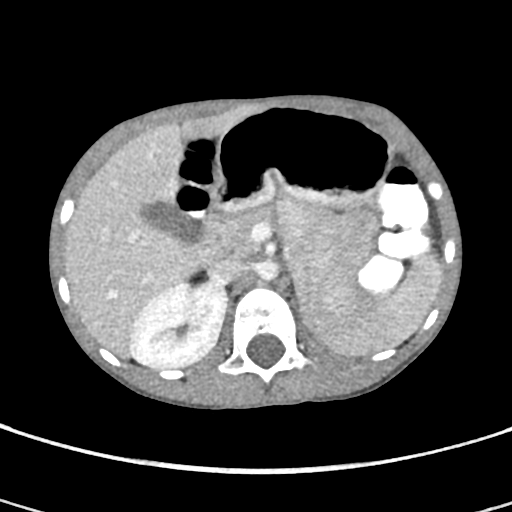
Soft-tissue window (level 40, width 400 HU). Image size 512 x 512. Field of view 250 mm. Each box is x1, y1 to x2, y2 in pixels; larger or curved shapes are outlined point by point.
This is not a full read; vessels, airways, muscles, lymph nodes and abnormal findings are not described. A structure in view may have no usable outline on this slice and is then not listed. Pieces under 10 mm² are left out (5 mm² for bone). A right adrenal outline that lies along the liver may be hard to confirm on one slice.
Axial CT, male, 5 years old, with contrast.
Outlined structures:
The spinal canal is at outline [260, 334, 271, 334, 277, 337, 284, 347, 284, 352, 282, 356, 273, 365, 268, 367, 258, 366, 250, 359, 247, 353, 247, 347, 250, 341]. The liver is at outline [244, 103, 266, 105, 237, 118, 218, 134, 190, 136, 185, 140, 176, 165, 175, 205, 156, 199, 139, 203, 136, 207, 137, 217, 149, 227, 186, 248, 195, 246, 195, 254, 203, 266, 184, 281, 157, 293, 141, 308, 129, 333, 130, 356, 124, 360, 104, 348, 87, 331, 70, 292, 65, 248, 78, 198, 101, 166, 138, 134, 169, 122, 218, 114, 230, 106]. The gallbladder is at outline [154, 201, 168, 203, 187, 214, 197, 216, 201, 219, 203, 227, 198, 240, 190, 246, 185, 246, 174, 237, 142, 220, 138, 216, 138, 206]. Spleen: outline [431, 254, 441, 263, 440, 286, 427, 313, 405, 339, 389, 349, 366, 356, 340, 356, 331, 350, 328, 345, 330, 341, 385, 302, 399, 287, 410, 266]. Stomach at outline [284, 104, 356, 116, 373, 124, 387, 137, 390, 148, 387, 171, 365, 200, 349, 206, 328, 206, 298, 199, 280, 190, 269, 201, 252, 207, 237, 211, 217, 208, 218, 148, 223, 133, 248, 114]. Pancreas at outline [270, 202, 273, 205, 273, 217, 271, 219, 263, 219, 254, 223, 250, 229, 251, 237, 253, 241, 259, 246, 259, 250, 256, 253, 244, 258, 230, 257, 228, 255, 228, 252, 234, 241, 237, 230, 234, 216, 241, 211, 255, 208]. Duodenum: outline [212, 207, 215, 207, 221, 213, 228, 213, 231, 216, 235, 227, 231, 245, 226, 253, 217, 260, 207, 260, 199, 257, 197, 254, 198, 243, 204, 231, 206, 214]. Small intestine: outline [280, 192, 308, 204, 329, 208, 350, 208, 366, 203, 380, 219, 375, 251, 355, 274, 356, 281, 380, 304, 326, 342, 315, 337, 304, 322, 282, 252, 275, 222, 275, 197]. Large intestine at outline [211, 136, 215, 137, 217, 145, 214, 203, 201, 217, 180, 209, 175, 201, 177, 167, 188, 139]; outline [394, 161, 407, 164, 420, 181, 429, 207, 431, 243, 429, 252, 410, 264, 399, 285, 382, 301, 358, 281, 357, 274, 376, 253, 382, 230, 382, 218, 368, 200, 379, 188]. The right kidney is at outline [209, 280, 219, 283, 227, 295, 221, 329, 213, 347, 196, 362, 179, 369, 154, 369, 136, 360, 130, 352, 130, 337, 144, 307, 169, 288, 183, 283, 194, 288]. The bones are at x1=59 y1=278 x2=69 y2=302; x1=60 y1=200 x2=73 y2=223; x1=100 y1=349 x2=119 y2=365; x1=160 y1=370 x2=182 y2=379; outline [258, 288, 276, 293, 287, 304, 295, 326, 296, 349, 306, 360, 301, 367, 294, 366, 276, 371, 267, 381, 254, 372, 233, 374, 219, 369, 219, 366, 233, 353, 236, 308, 249, 292] with a hole [266, 331, 275, 334, 286, 348, 279, 361, 267, 370, 257, 366, 245, 352, 249, 340, 257, 332]; x1=374 y1=351 x2=391 y2=359; x1=424 y1=310 x2=437 y2=329; x1=429 y1=183 x2=441 y2=198; x1=445 y1=240 x2=454 y2=262. Skin surface: outline [306, 94, 351, 98, 387, 109, 421, 141, 439, 167, 453, 197, 463, 251, 457, 292, 443, 326, 394, 377, 380, 387, 350, 399, 259, 409, 189, 411, 163, 405, 135, 393, 84, 352, 70, 332, 54, 296, 48, 265, 48, 240, 54, 207, 68, 175, 80, 157, 105, 132, 139, 114, 208, 98, 278, 99].